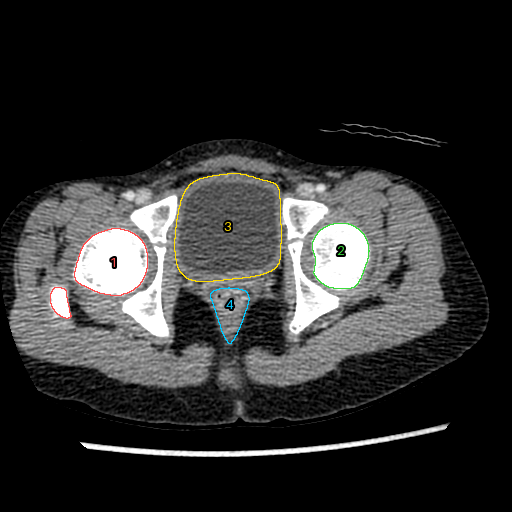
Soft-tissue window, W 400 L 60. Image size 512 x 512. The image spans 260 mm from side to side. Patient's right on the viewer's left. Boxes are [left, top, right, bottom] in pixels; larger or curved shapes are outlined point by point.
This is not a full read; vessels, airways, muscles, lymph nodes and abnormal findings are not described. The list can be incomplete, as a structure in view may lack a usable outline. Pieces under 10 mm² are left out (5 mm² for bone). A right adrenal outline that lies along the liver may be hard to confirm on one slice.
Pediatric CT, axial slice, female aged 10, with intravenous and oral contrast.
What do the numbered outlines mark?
1: head of the right femur
2: head of the left femur
3: bladder
4: rectum
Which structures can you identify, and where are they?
- Bladder: outline 227,173 246,174 277,185 281,224 279,263 271,271 250,277 213,281 188,279 179,271 174,251 180,200 193,181
- Rectum: outline 228,287 245,290 249,297 242,322 231,343 227,342 221,331 210,298 210,293 213,290
- Head of the right femur: outline 54,287 61,287 66,290 66,296 71,315 68,318 62,317 57,314 51,306 50,293; outline 111,228 120,228 134,233 142,240 147,252 147,268 142,281 133,290 121,295 99,293 81,285 74,277 76,262 83,244 92,235
- Head of the left femur: outline 333,223 348,223 355,226 364,234 368,243 368,258 363,273 358,283 351,288 328,287 321,283 313,273 315,257 312,241 320,229
- Remaining bones: outline 169,196 173,196 176,200 175,216 166,232 165,240 157,244 165,250 161,274 161,308 168,329 166,335 158,336 126,313 122,305 129,297 128,294 136,288 139,291 145,290 152,283 158,269 156,246 147,234 134,223 132,214 140,208; outline 287,198 318,202 327,210 301,239 299,264 303,274 309,280 315,283 318,281 325,286 330,293 337,297 338,301 333,309 318,316 297,332 290,328 296,309 296,284 294,265 288,248 291,240 288,237 283,216 283,204
- Body surface (skin): outline 227,138 263,142 323,164 379,168 408,178 431,192 453,222 485,288 488,317 476,343 450,364 377,403 311,422 240,423 218,428 142,423 56,399 40,390 22,359 1,300 1,222 25,197 50,184 136,172 192,144